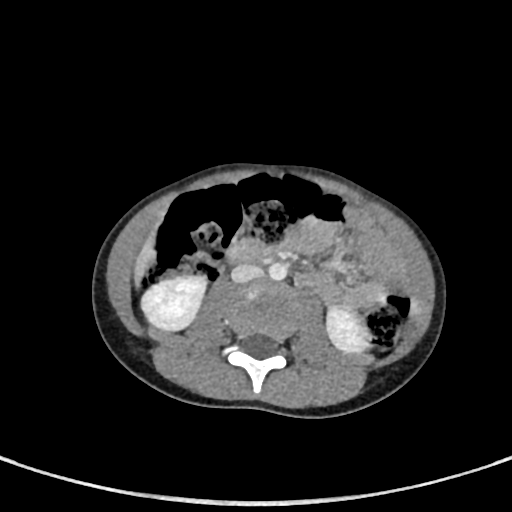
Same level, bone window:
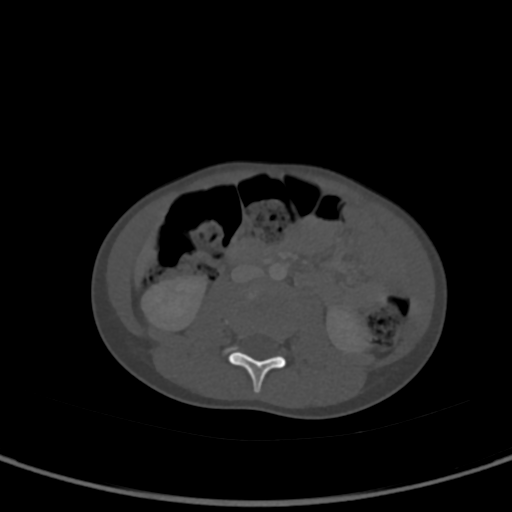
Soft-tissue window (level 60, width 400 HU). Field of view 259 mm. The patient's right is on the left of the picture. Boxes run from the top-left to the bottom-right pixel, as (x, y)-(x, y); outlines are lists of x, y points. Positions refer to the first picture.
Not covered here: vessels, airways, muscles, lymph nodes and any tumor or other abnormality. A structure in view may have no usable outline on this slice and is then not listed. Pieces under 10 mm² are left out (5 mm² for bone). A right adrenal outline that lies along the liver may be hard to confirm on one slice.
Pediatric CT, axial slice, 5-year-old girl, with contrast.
Outlined structures:
Liver at outline (156, 222) (157, 227) (155, 232) (151, 260) (147, 269) (140, 278) (136, 288) (133, 277) (133, 265) (136, 256) (149, 230); about 1.8 cm² on this slice. Large intestine at outline (263, 170) (294, 173) (320, 185) (323, 195) (314, 211) (288, 228) (285, 239) (279, 243) (269, 245) (251, 236) (237, 239) (227, 252) (223, 274) (213, 285) (201, 274) (180, 273) (162, 278) (142, 292) (138, 290) (152, 263) (160, 220) (177, 194) (238, 180); (363, 293)-(410, 352); about 35.1 cm² on this slice. The right kidney is at outline (178, 275) (203, 277) (207, 282) (205, 292) (192, 321) (187, 327) (173, 331) (158, 329) (145, 317) (140, 306) (140, 300) (144, 293) (154, 284); about 7.2 cm² on this slice. Small intestine at outline (326, 191) (364, 205) (392, 232) (407, 258) (411, 276) (410, 295) (384, 292) (359, 316) (345, 305) (326, 304) (311, 287) (300, 282) (300, 274) (313, 268) (329, 270) (346, 283) (362, 280) (364, 268) (353, 250) (351, 237) (337, 237) (329, 249) (314, 258) (280, 250) (273, 257) (265, 257) (255, 264) (228, 265) (230, 249) (242, 238) (254, 238) (268, 246) (283, 242) (289, 229) (315, 212); about 24.4 cm² on this slice. Left kidney at (326, 305)-(368, 354); about 4.1 cm² on this slice. Skeleton at outline (233, 348) (256, 360) (264, 360) (274, 356) (281, 356) (285, 360) (285, 363) (282, 367) (275, 367) (270, 369) (265, 374) (259, 390) (256, 391) (254, 389) (252, 379) (246, 369) (239, 365) (235, 365) (229, 361) (227, 350). The outer skin contour is at outline (228, 163) (310, 167) (334, 172) (389, 200) (422, 229) (443, 269) (445, 313) (431, 353) (403, 386) (372, 405) (344, 415) (290, 417) (253, 409) (205, 407) (180, 401) (141, 381) (112, 354) (100, 334) (92, 306) (94, 266) (108, 233) (133, 205) (148, 194) (203, 169).